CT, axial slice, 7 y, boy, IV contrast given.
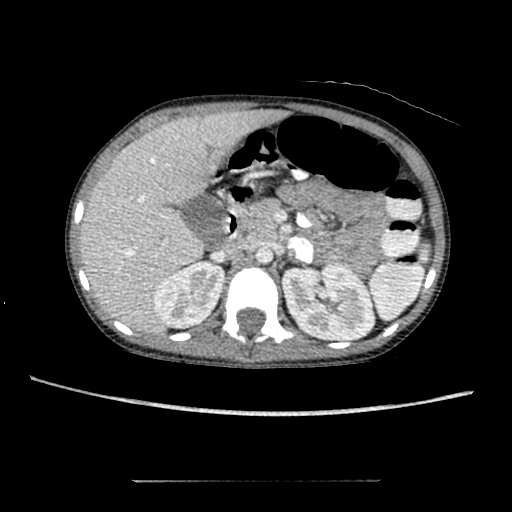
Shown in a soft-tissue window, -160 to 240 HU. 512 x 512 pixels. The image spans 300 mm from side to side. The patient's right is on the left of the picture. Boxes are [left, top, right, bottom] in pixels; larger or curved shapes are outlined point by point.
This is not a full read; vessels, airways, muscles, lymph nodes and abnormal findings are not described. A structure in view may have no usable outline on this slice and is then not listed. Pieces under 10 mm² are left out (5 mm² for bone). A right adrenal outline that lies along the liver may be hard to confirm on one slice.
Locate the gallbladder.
At [180, 194, 224, 246].
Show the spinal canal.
At [236, 308, 265, 333].
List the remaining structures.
- Liver: outline 258,109 291,113 241,135 223,156 205,188 184,197 177,206 179,217 204,246 204,252 199,259 163,277 151,293 151,313 165,326 165,334 138,331 109,315 99,304 86,273 79,238 93,188 111,161 145,133 176,118
- Pancreas: [246, 198, 280, 241]
- Duodenum: outline 234,184 250,184 256,189 257,195 246,208 246,232 235,245 225,248 220,244 226,233 226,202 228,198 227,188; [286, 235, 313, 262]
- Small intestine: outline 313,177 341,190 382,195 385,224 377,242 383,259 371,269 365,281 344,261 328,260 316,265 313,241 296,232 296,210 275,192 280,184
- Large intestine: outline 304,114 335,119 382,140 398,155 402,176 413,181 419,189 422,199 420,233 431,245 430,256 424,264 423,281 417,296 391,320 379,317 369,289 373,271 385,259 380,244 387,224 382,192 345,189 318,175 296,180 279,167 226,175 216,184 211,181 220,164 247,134 284,118
- Right kidney: outline 199,261 212,262 224,271 216,303 208,316 200,323 186,328 169,327 154,313 154,294 165,279
- Left kidney: outline 329,262 346,265 361,280 369,294 375,323 370,331 357,339 314,337 297,325 288,308 282,286 284,272 293,267 321,271
- Bones: [74, 202, 83, 222]; [79, 270, 89, 289]; [114, 321, 131, 334]; [170, 333, 189, 340]; outline 245,268 258,268 273,281 277,292 277,321 284,330 292,334 290,337 277,342 273,337 267,336 257,341 259,337 264,335 261,329 265,323 266,314 262,309 251,306 240,308 235,316 238,324 236,334 242,336 243,341 232,336 223,328 226,322 226,302 230,283 234,276; [330, 342, 348, 348]; [383, 324, 397, 336]; [424, 270, 435, 288]
- Skin surface: outline 207,94 299,96 334,102 384,120 423,154 437,178 447,208 449,260 443,284 431,309 391,350 360,363 322,367 248,369 199,365 155,359 127,351 110,340 91,319 72,283 64,246 68,207 81,174 93,157 143,111 175,98